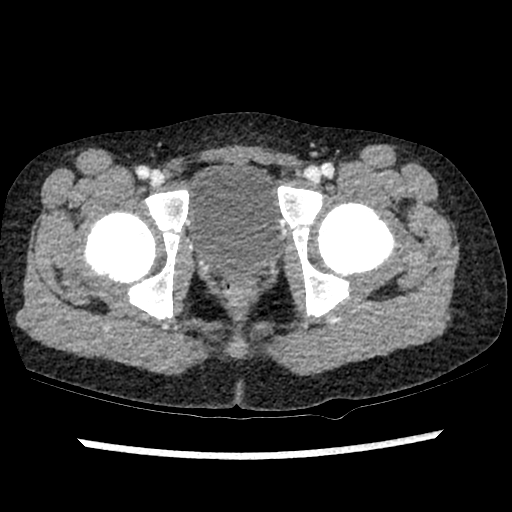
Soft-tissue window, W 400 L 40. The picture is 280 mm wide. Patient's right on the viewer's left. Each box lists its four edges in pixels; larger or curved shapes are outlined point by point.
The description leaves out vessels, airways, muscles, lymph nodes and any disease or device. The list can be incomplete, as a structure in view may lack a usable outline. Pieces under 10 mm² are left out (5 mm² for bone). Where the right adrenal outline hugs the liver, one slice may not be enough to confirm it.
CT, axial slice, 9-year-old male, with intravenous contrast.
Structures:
Bladder: outline (216, 165) (255, 166) (271, 177) (282, 242) (278, 255) (270, 263) (244, 271) (215, 273) (204, 268) (198, 259) (189, 221) (191, 183) (199, 170). Rectum: left=222, top=273, right=259, bottom=327. The head of the right femur is at outline (120, 212) (128, 213) (145, 224) (154, 241) (154, 256) (150, 267) (143, 275) (131, 281) (118, 283) (102, 279) (93, 272) (86, 260) (85, 243) (90, 229) (99, 219). The head of the left femur is at outline (347, 203) (361, 204) (372, 209) (383, 219) (391, 233) (394, 241) (393, 253) (387, 261) (376, 268) (358, 273) (341, 273) (331, 268) (320, 253) (318, 234) (322, 222) (330, 211). The remaining bones are at outline (176, 190) (187, 191) (188, 212) (186, 221) (180, 230) (173, 268) (172, 315) (159, 319) (132, 304) (129, 301) (128, 292) (137, 283) (157, 275) (167, 260) (164, 233) (150, 214) (145, 200) (156, 193); outline (280, 186) (311, 190) (322, 196) (320, 210) (313, 222) (307, 226) (309, 229) (307, 260) (319, 272) (332, 274) (348, 282) (348, 296) (319, 316) (308, 315) (306, 311) (303, 273) (292, 233) (295, 229) (284, 221) (280, 210) (277, 194). The body surface (skin) is at outline (230, 112) (257, 112) (318, 126) (378, 132) (426, 146) (449, 160) (470, 184) (485, 209) (509, 283) (509, 298) (501, 325) (490, 345) (450, 373) (411, 389) (371, 399) (336, 400) (308, 409) (281, 412) (150, 405) (74, 387) (29, 368) (18, 349) (1, 299) (1, 213) (19, 173) (42, 152) (74, 140) (110, 132) (156, 128).